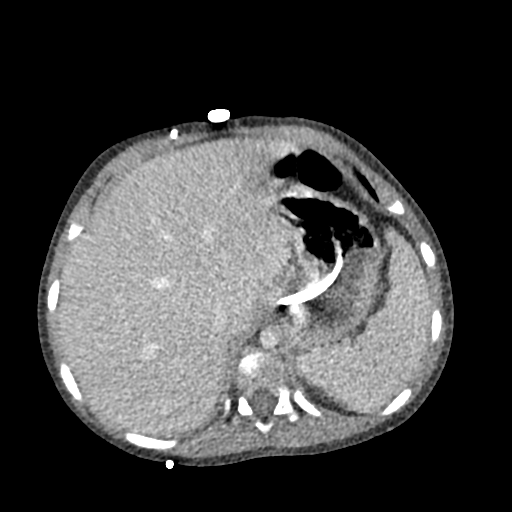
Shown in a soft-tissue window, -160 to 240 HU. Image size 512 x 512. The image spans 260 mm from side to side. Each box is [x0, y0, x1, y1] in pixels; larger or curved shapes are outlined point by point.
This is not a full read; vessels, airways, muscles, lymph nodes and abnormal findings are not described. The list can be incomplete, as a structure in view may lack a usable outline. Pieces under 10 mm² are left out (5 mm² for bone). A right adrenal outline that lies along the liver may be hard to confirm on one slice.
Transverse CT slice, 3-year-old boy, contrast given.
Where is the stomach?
Outline 287,188 317,192 358,209 377,231 383,247 373,299 364,318 341,339 303,351 287,345 279,327 266,316 267,306 294,249 293,233 277,208 280,192; 34.5 cm².
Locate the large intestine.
Outline 295,143 304,143 319,149 344,170 347,178 347,188 341,195 332,196 314,189 297,186 279,186 270,179 268,168 273,158; 7.5 cm².
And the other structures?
Liver: outline 230,136 267,137 291,143 278,152 267,167 267,177 278,189 277,212 292,236 288,263 263,311 236,344 223,392 207,420 180,435 148,435 124,429 106,419 86,400 66,365 59,321 62,268 95,208 125,171 168,150; 130.5 cm²
Spinal canal: [248, 387, 277, 416]
Spleen: outline 387,225 407,240 423,270 431,311 430,338 425,360 415,378 381,409 361,413 337,404 307,381 295,369 293,359 298,354 359,336 367,328 371,314 384,306 386,293 392,286 387,271 392,249 384,236; 30.0 cm²
Bones: [48, 280, 59, 310]; [61, 364, 81, 399]; [68, 224, 81, 239]; outline 129,433 135,433 157,440 174,441 175,443 171,447 167,448 141,446 130,441 126,437 126,435; [238, 397, 252, 415]; [240, 353, 260, 373]; [256, 422, 271, 431]; [274, 388, 292, 414]; [294, 391, 319, 415]; [383, 389, 410, 414]; [389, 201, 403, 213]; [420, 243, 434, 266]; [431, 310, 441, 340]
Skin surface: outline 218,111 238,115 302,117 345,132 386,167 431,224 443,251 451,284 451,344 441,374 426,399 410,417 393,429 361,443 324,453 261,457 224,465 170,465 132,455 102,439 77,418 59,394 40,346 38,290 48,247 70,194 88,166 121,140